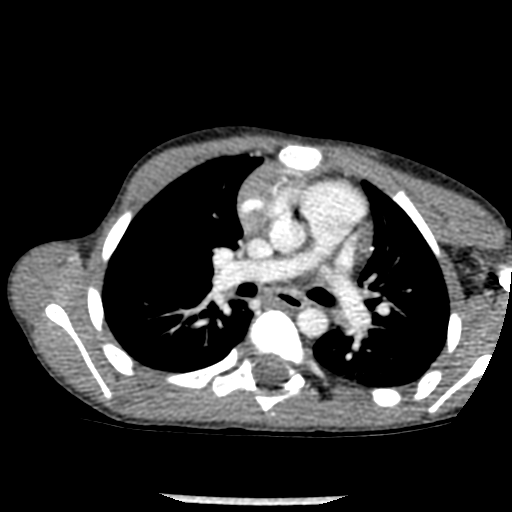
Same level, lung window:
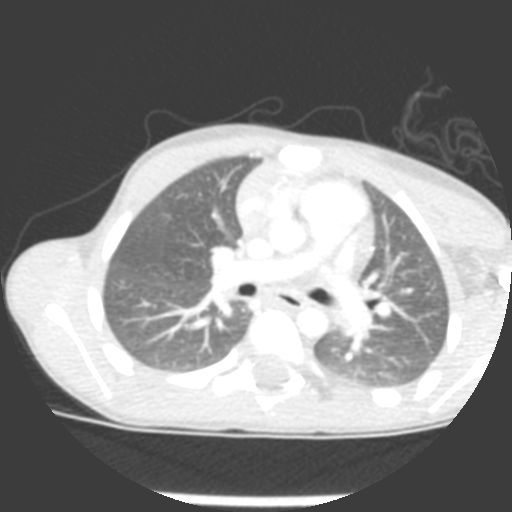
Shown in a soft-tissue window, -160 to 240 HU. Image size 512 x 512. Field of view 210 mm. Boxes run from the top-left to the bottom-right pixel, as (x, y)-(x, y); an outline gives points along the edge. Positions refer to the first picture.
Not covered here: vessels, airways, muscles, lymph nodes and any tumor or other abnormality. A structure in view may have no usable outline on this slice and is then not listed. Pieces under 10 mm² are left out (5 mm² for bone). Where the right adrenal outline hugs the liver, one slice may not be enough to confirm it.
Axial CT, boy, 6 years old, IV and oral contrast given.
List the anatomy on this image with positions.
Spinal canal: (255, 356)-(286, 384)
Right lung: outline (244, 154) (258, 161) (237, 193) (236, 212) (242, 234) (233, 247) (222, 247) (214, 252) (207, 296) (221, 309) (225, 309) (232, 300) (244, 302) (251, 312) (247, 330) (225, 356) (204, 367) (170, 371) (145, 365) (122, 347) (106, 320) (102, 294) (110, 258) (139, 211) (169, 183) (209, 160)
Left lung: (314, 334)-(346, 363); outline (372, 190) (393, 202) (416, 228) (437, 264) (447, 297) (447, 326) (439, 351) (418, 376) (403, 382) (370, 372) (360, 360) (363, 352) (372, 351) (365, 343) (371, 330) (379, 326) (376, 320) (399, 310) (384, 290) (385, 280) (376, 282) (379, 277) (377, 271) (364, 276) (376, 249) (375, 217) (369, 194)
Heart: outline (313, 175) (338, 177) (354, 184) (364, 195) (371, 216) (370, 244) (359, 268) (349, 277) (324, 286) (300, 285) (284, 278) (268, 259) (263, 241) (264, 216) (277, 192) (294, 180)
Thymus: outline (272, 160) (276, 160) (287, 167) (292, 175) (271, 195) (257, 224) (254, 227) (247, 228) (241, 223) (238, 214) (238, 195) (240, 188) (245, 179) (254, 170)
Esophagus: (266, 287)-(305, 310)
Bones: outline (53, 303) (58, 305) (68, 317) (73, 330) (87, 352) (93, 366) (109, 390) (109, 397) (106, 397) (104, 395) (98, 381) (88, 367) (73, 338) (65, 329) (51, 320) (46, 315) (45, 309) (50, 304); (87, 288)-(102, 330); (102, 213)-(130, 259); (103, 344)-(132, 374); outline (234, 349) (237, 353) (235, 363) (229, 368) (212, 376) (203, 386) (199, 388) (178, 385) (168, 380) (170, 377) (175, 375) (194, 372) (212, 366) (222, 361); outline (246, 360) (251, 365) (251, 374) (256, 388) (254, 390) (237, 388) (225, 395) (218, 396) (212, 388) (214, 380) (218, 376) (224, 377) (236, 371); (251, 310)-(302, 362); outline (295, 374) (299, 374) (304, 382) (298, 391) (277, 401) (267, 410) (264, 410) (256, 399) (256, 397) (284, 396) (289, 392) (285, 389) (284, 385); (279, 146)-(320, 170); (373, 389)-(400, 406); outline (400, 191) (403, 192) (404, 195) (411, 202) (434, 237) (439, 251) (437, 254) (433, 250) (412, 218) (394, 199) (394, 196); (415, 371)-(440, 399); outline (486, 354) (488, 354) (490, 357) (482, 373) (472, 378) (454, 391) (434, 411) (429, 411) (429, 408) (468, 372) (475, 361); (448, 314)-(461, 351)
Skin surface: outline (227, 125) (258, 126) (348, 140) (405, 156) (469, 187) (510, 222) (510, 307) (481, 376) (452, 416) (427, 427) (359, 437) (320, 433) (281, 436) (244, 430) (142, 426) (99, 413) (66, 390) (44, 368) (6, 298) (6, 282) (19, 259) (41, 244) (79, 236) (92, 229) (110, 208) (130, 170) (155, 147) (189, 132)